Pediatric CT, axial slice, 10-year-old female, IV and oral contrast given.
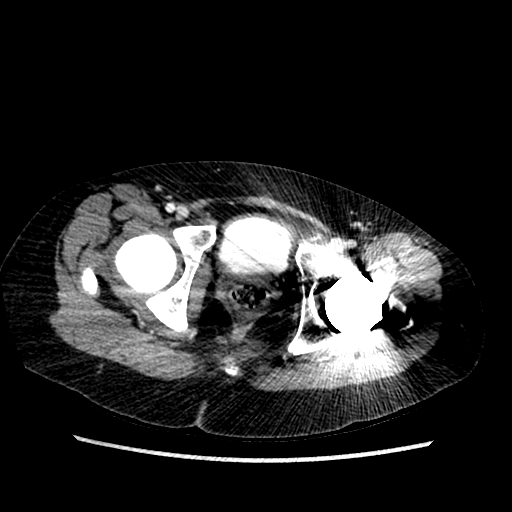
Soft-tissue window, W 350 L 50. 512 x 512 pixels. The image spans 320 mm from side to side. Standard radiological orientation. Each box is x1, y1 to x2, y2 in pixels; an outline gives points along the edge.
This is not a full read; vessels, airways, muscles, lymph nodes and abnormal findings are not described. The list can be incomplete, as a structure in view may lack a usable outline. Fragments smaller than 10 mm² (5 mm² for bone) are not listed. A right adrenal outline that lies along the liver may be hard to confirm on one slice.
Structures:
Right femoral head: outline [86, 267, 88, 267, 91, 270, 96, 279, 96, 290, 94, 293, 89, 292, 85, 288, 82, 280, 83, 271]; outline [142, 235, 154, 235, 165, 241, 171, 248, 175, 259, 173, 274, 169, 281, 152, 291, 140, 291, 131, 287, 119, 272, 115, 262, 119, 249, 130, 239]
Urinary bladder: outline [250, 213, 273, 216, 292, 228, 294, 244, 291, 262, 282, 275, 267, 279, 247, 278, 228, 273, 219, 266, 216, 254, 222, 226, 231, 218]
Rectum: outline [246, 280, 261, 282, 269, 289, 270, 296, 268, 303, 260, 312, 241, 323, 234, 315, 228, 302, 227, 295, 229, 290, 233, 286]
Other bones: outline [191, 225, 213, 225, 215, 227, 215, 240, 201, 253, 191, 279, 186, 303, 187, 327, 185, 330, 176, 331, 162, 322, 146, 305, 146, 302, 155, 294, 153, 292, 155, 290, 165, 291, 181, 278, 186, 263, 173, 232, 177, 228]; outline [314, 283, 315, 285, 312, 290, 314, 305, 317, 311, 317, 315, 323, 324, 321, 325, 316, 323, 314, 318, 310, 315, 311, 313, 308, 309, 309, 306, 307, 301, 304, 306, 304, 321, 298, 337, 305, 341, 307, 344, 315, 344, 323, 340, 324, 343, 322, 346, 322, 351, 320, 352, 318, 350, 317, 353, 315, 351, 312, 351, 294, 354, 288, 350, 288, 347, 294, 339, 300, 325, 302, 301, 304, 298, 306, 300, 308, 299]; outline [304, 240, 310, 248, 352, 264, 371, 282, 377, 274, 384, 279, 387, 297, 380, 308, 382, 317, 368, 330, 361, 342, 347, 345, 330, 342, 341, 332, 328, 319, 324, 300, 325, 293, 339, 277, 334, 274, 316, 277, 315, 271, 306, 263, 311, 259, 308, 252, 300, 256, 300, 270, 295, 255]; x1=389 y1=294 x2=396 y2=306
Skin surface: outline [195, 160, 268, 164, 333, 182, 387, 206, 440, 242, 466, 268, 481, 303, 484, 342, 471, 372, 462, 381, 433, 397, 386, 417, 331, 433, 268, 441, 249, 441, 195, 429, 172, 429, 141, 423, 99, 407, 34, 373, 18, 349, 1, 297, 1, 259, 26, 224, 51, 198, 76, 184, 137, 166]